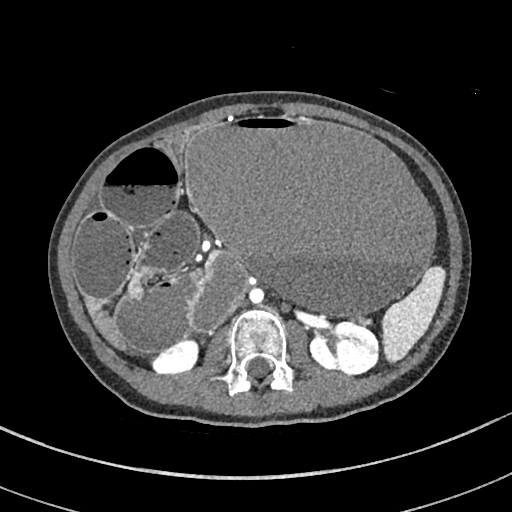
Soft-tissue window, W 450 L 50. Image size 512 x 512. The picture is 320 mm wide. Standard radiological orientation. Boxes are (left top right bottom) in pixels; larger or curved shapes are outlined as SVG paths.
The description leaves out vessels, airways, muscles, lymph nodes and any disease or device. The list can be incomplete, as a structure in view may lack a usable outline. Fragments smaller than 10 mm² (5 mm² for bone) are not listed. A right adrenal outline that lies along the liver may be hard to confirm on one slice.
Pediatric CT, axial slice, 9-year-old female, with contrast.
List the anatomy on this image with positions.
| Organ or tissue | Where |
|---|---|
| Spinal canal | (248 357 269 377) |
| Spleen | outline M438 266L445 269V279L429 325L423 335L400 360L388 361L384 355L382 331V321L385 314L395 303L408 296L421 283L426 270Z; 12.5 cm² |
| Stomach | outline M303 121L340 124L382 143L410 173L431 210L434 242L427 265L411 285L375 309L356 315L336 316L306 309L288 300L263 282L216 235L188 196L185 156L190 140L198 132L220 124L231 128L275 131L296 128Z; 140.4 cm² |
| Pancreas | (350 316 366 326) |
| Duodenum | outline M222 250L232 253L243 265L248 279L247 288L238 303L217 326L209 331L201 332L193 327L190 320L192 304L200 284L216 256Z; (231 118 297 128); 14.1 cm² |
| Small intestine | outline M144 147L162 152L173 165L179 178L177 204L199 227L197 249L191 259L172 271L143 273L138 268L140 258L154 227L130 225L128 231L135 256L133 268L123 286L101 302V308L110 318L125 296L137 300L156 284L199 269L203 273L187 311L189 333L156 352L129 353L111 345L96 327L74 279L71 245L80 222L100 206L98 191L104 179L127 154Z; 69.1 cm² |
| Large intestine | outline M206 122L207 123L194 132L185 143L183 149L182 174L176 168L171 158L166 153L155 147L153 144L155 141L171 134Z; 3.5 cm² |
| Right kidney | (153 340 198 373); 4.4 cm² |
| Left kidney | (310 322 378 375); 9.1 cm² |
| Bones | outline M252 310L270 313L278 319L283 328L285 362L294 374L289 390L275 389L272 386L275 366L262 355L250 358L244 366L249 383V387L245 391L232 394L225 380L212 379L222 377L229 371L232 363L230 340L232 329L243 314Z |
| Skin surface | outline M257 90L308 92L346 102L400 127L429 152L453 185L467 222L471 271L465 309L449 345L430 371L402 396L368 411L325 423L249 428L152 417L130 407L110 391L68 341L54 306L48 277L52 229L79 178L114 141L196 100Z |